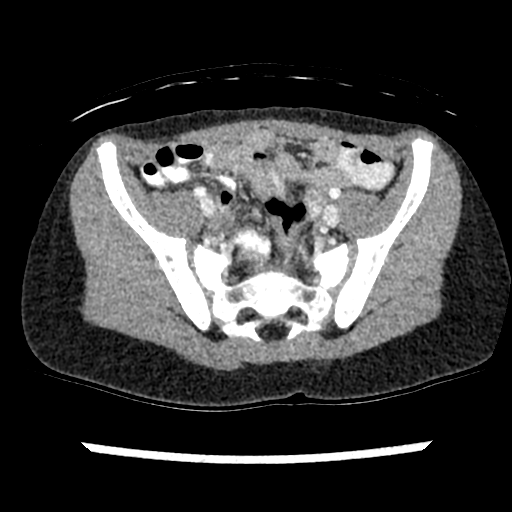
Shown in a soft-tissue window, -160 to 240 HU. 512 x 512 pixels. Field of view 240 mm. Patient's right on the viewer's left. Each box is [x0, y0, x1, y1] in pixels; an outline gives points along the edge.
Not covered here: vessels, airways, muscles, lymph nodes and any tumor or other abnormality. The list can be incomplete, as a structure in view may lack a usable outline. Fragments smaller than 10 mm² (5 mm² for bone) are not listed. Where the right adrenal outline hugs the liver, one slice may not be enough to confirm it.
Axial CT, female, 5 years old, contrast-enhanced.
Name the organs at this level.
Small intestine and large intestine.
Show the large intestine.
Outline 274,196 287,201 302,200 306,204 309,212 299,235 295,258 290,265 286,265 280,257 265,208 266,200.
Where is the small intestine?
Outline 259,127 266,127 279,136 297,160 313,154 308,144 315,140 356,142 390,160 395,176 379,191 329,188 325,203 313,223 308,222 310,210 303,199 305,189 295,183 285,185 286,199 268,196 263,202 263,220 253,220 249,216 252,209 250,195 239,179 235,200 238,220 263,232 272,243 272,253 266,261 259,265 249,264 238,255 229,237 210,229 217,203 216,187 208,179 193,177 177,187 157,188 141,179 139,166 152,149 162,144 223,141.
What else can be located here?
- Skeleton: outline 418,139 432,145 427,188 390,246 355,319 345,327 340,326 335,320 332,304 316,329 303,329 291,337 289,334 294,324 305,326 309,320 300,307 292,305 274,316 265,316 249,306 242,307 234,320 238,325 254,323 256,339 227,333 224,322 214,315 204,329 192,321 151,248 112,203 98,156 98,148 102,144 110,142 115,147 119,173 133,205 154,229 185,241 191,270 195,268 194,252 199,246 226,255 228,263 220,277 229,289 269,272 283,274 306,287 315,288 321,279 314,265 317,253 346,246 348,262 345,273 327,291 334,302 354,267 357,241 381,233 398,212 412,176 412,144 with a hole 205,287 214,295 211,306 203,294
- Outer skin contour: outline 266,106 318,107 419,124 444,139 460,155 489,206 511,262 510,301 494,345 485,359 465,371 382,395 347,400 291,397 231,407 196,407 153,401 69,377 42,363 30,348 23,330 22,282 30,244 44,205 74,153 95,134 123,124 205,109